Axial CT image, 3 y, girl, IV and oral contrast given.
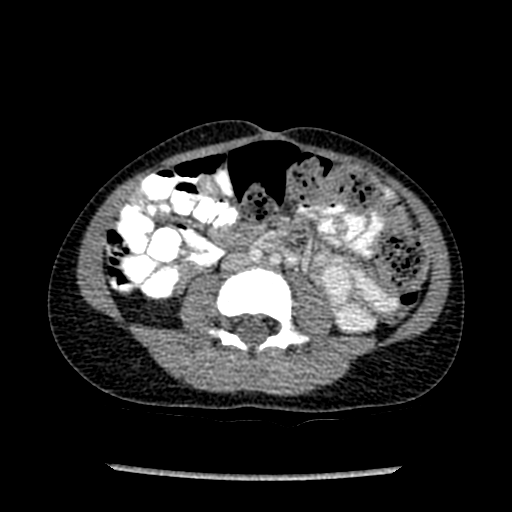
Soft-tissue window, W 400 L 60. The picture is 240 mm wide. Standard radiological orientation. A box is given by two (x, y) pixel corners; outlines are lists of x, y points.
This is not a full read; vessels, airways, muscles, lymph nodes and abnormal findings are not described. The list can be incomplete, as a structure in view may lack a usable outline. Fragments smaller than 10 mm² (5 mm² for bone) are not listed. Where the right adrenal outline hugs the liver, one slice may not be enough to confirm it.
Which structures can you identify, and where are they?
| Organ or tissue | Where |
|---|---|
| Large intestine | (103, 226)-(133, 291); (132, 196)-(169, 215); outline (263, 138) (284, 139) (301, 150) (313, 150) (362, 169) (379, 183) (384, 200) (403, 205) (410, 223) (422, 233) (429, 252) (427, 274) (421, 282) (421, 294) (414, 306) (402, 309) (399, 298) (372, 268) (368, 247) (387, 223) (373, 208) (351, 211) (340, 200) (327, 200) (319, 206) (303, 199) (292, 211) (278, 212) (263, 230) (252, 229) (246, 224) (228, 175) (228, 154) (242, 144) |
| Small intestine | outline (224, 150) (227, 150) (224, 171) (229, 191) (243, 227) (249, 233) (267, 232) (279, 217) (292, 214) (304, 202) (318, 209) (338, 202) (351, 214) (375, 215) (381, 221) (381, 227) (365, 246) (368, 268) (396, 300) (400, 309) (399, 319) (379, 318) (374, 328) (369, 330) (342, 329) (334, 322) (330, 302) (312, 281) (289, 266) (278, 253) (258, 249) (224, 255) (212, 268) (197, 272) (176, 296) (152, 299) (144, 294) (122, 267) (122, 259) (132, 254) (134, 248) (118, 230) (120, 207) (125, 202) (135, 202) (150, 218) (170, 217) (173, 210) (168, 200) (140, 198) (134, 187) (158, 168); (384, 183)-(400, 198) |
| Bones | outline (257, 268) (271, 270) (285, 281) (292, 302) (289, 328) (305, 336) (306, 340) (300, 343) (289, 343) (284, 348) (277, 346) (260, 348) (268, 337) (279, 333) (282, 328) (279, 320) (260, 312) (254, 314) (245, 312) (229, 316) (219, 310) (217, 307) (219, 291) (226, 280) (240, 272); (219, 331)-(245, 349) |
| Skin surface | outline (220, 120) (246, 122) (271, 134) (297, 128) (320, 128) (342, 134) (388, 159) (436, 204) (459, 252) (464, 281) (464, 313) (455, 357) (443, 377) (429, 391) (404, 403) (331, 413) (168, 408) (114, 397) (88, 382) (67, 361) (50, 327) (48, 287) (54, 261) (72, 224) (92, 196) (128, 163) (184, 130) |